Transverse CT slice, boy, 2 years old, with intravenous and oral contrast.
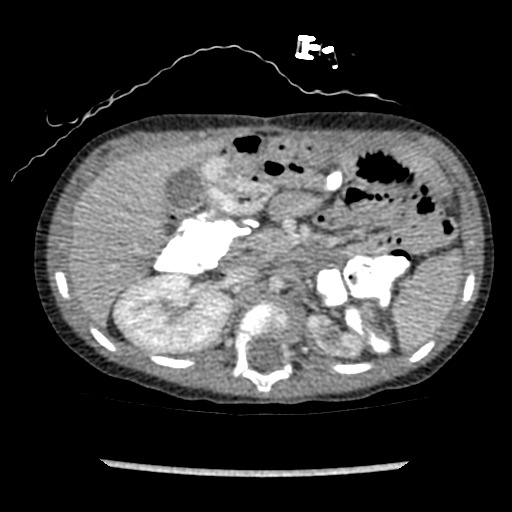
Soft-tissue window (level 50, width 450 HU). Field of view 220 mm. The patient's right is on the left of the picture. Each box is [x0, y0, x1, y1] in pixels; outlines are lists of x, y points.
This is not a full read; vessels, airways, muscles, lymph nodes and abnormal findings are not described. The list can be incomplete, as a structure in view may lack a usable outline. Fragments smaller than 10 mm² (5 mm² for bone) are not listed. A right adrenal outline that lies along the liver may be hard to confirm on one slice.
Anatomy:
| Structure | Location |
|---|---|
| Spinal canal | [247, 335, 278, 372] |
| Liver | outline 217,138 224,141 214,154 175,167 164,177 161,195 165,233 161,246 148,269 113,295 101,325 86,311 72,276 73,226 79,200 94,180 118,160 |
| Gallbladder | [165, 168, 205, 210] |
| Spleen | outline 453,248 463,251 454,297 432,333 418,347 404,352 398,338 394,304 423,262 |
| Pancreas | [250, 229, 291, 245] |
| Duodenum | [226, 240, 347, 268] |
| Small intestine | outline 236,134 380,138 406,144 435,160 444,170 455,199 459,235 422,253 395,248 352,251 347,244 377,234 387,227 344,225 326,228 315,224 312,221 314,214 330,206 336,197 328,191 313,188 281,187 252,214 211,207 207,204 208,186 199,164 216,155; [269, 191, 323, 217] |
| Large intestine | outline 211,209 230,216 254,218 261,223 261,226 252,234 234,237 220,262 209,271 197,274 179,271 153,272 151,270 154,263 179,223 193,214; outline 357,253 397,254 409,261 409,267 396,278 391,289 388,329 392,344 386,353 372,351 359,333 350,330 340,317 320,302 316,293 314,280 319,270 340,268; [326, 169, 343, 190] |
| Right kidney | outline 167,274 182,275 191,285 211,286 231,299 227,319 210,343 184,352 156,353 134,343 119,326 114,308 120,296 141,280 |
| Left kidney | [305, 316, 362, 356] |
| Bones | [55, 272, 68, 297]; [91, 328, 115, 351]; [151, 356, 193, 368]; outline 262,303 270,304 274,307 272,308 273,310 278,309 271,314 269,321 265,323 262,328 264,331 262,330 259,333 251,335 245,343 247,367 262,375 282,370 288,364 291,368 288,376 275,381 268,391 260,391 257,385 248,377 245,377 241,373 238,375 234,375 233,373 238,360 236,340 239,333 243,330 240,328 242,320 247,312; [333, 364, 370, 374]; [409, 341, 433, 361]; [463, 274, 474, 301] |
| Skin surface | outline 317,110 375,110 416,119 455,145 479,181 491,221 491,286 483,312 471,334 436,372 414,385 355,401 220,405 179,399 111,376 85,361 62,340 48,319 38,294 34,269 35,236 52,188 84,144 110,128 153,115 270,116 |